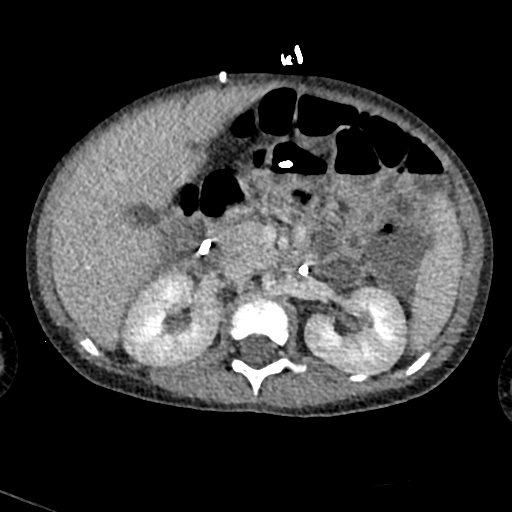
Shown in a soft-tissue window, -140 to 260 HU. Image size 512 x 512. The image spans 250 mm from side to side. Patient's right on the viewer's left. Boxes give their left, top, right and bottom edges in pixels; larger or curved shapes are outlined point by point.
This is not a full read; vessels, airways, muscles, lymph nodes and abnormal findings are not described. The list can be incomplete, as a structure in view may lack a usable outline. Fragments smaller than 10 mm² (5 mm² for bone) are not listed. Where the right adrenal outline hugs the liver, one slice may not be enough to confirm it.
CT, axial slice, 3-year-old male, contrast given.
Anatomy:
Spinal canal: left=240, top=335, right=274, bottom=364
Liver: outline (254, 86) (271, 87) (238, 108) (199, 146) (203, 154) (201, 164) (173, 189) (165, 206) (142, 198) (128, 199) (120, 205) (119, 216) (123, 223) (133, 230) (154, 235) (157, 251) (122, 314) (117, 345) (106, 348) (98, 344) (67, 312) (53, 272) (52, 224) (57, 204) (69, 180) (104, 137) (139, 114) (171, 100) (186, 103) (206, 92)
Gallbladder: left=121, top=200, right=161, bottom=230
Spleen: outline (436, 192) (449, 198) (457, 219) (461, 236) (459, 275) (453, 306) (447, 320) (426, 346) (414, 352) (410, 346) (412, 306) (423, 256) (434, 246) (430, 199)
Pancreas: left=220, top=214, right=275, bottom=268
Duodenum: outline (215, 167) (227, 167) (236, 174) (247, 192) (249, 202) (231, 212) (219, 227) (219, 239) (227, 253) (224, 266) (212, 276) (201, 277) (190, 269) (189, 255) (205, 233) (200, 216) (200, 183) (205, 173)
Small intestine: outline (373, 113) (401, 124) (438, 154) (447, 170) (449, 190) (436, 190) (429, 196) (428, 226) (396, 212) (384, 213) (376, 220) (363, 243) (363, 276) (359, 284) (341, 287) (324, 278) (287, 272) (281, 266) (281, 260) (290, 246) (292, 229) (260, 200) (246, 170) (247, 151) (257, 144) (283, 139) (315, 142) (326, 140) (345, 128) (362, 130)
Large intestine: outline (187, 181) (193, 181) (197, 185) (197, 212) (203, 233) (190, 248) (185, 269) (162, 271) (144, 283) (160, 248) (157, 230) (161, 225) (163, 213) (168, 207) (174, 191); outline (277, 86) (292, 86) (303, 92) (350, 102) (368, 110) (369, 117) (363, 127) (341, 127) (319, 139) (305, 139) (296, 135) (278, 138) (266, 134) (247, 140) (230, 139) (226, 132) (230, 119); outline (390, 214) (426, 226) (432, 236) (432, 245) (421, 256) (409, 302) (381, 287) (370, 275) (366, 264) (367, 238) (379, 219)
Right kidney: outline (172, 271) (187, 274) (195, 292) (207, 291) (215, 295) (217, 329) (209, 344) (187, 361) (171, 365) (144, 363) (132, 357) (122, 344) (124, 321) (140, 292) (159, 276)
Left kidney: outline (365, 287) (378, 288) (391, 294) (397, 300) (406, 323) (405, 346) (398, 359) (387, 369) (371, 374) (346, 371) (322, 360) (312, 352) (304, 337) (306, 321) (316, 313) (329, 317) (333, 329) (340, 336) (371, 328) (373, 321) (370, 314) (350, 304) (350, 295)
Bones: left=82, top=340, right=96, bottom=353; left=232, top=300, right=287, bottom=344; outline (282, 359) (285, 359) (296, 366) (301, 366) (303, 369) (297, 371) (287, 365) (278, 372) (267, 375) (261, 381) (257, 389) (254, 389) (247, 377) (241, 372) (234, 369) (232, 365) (234, 361) (239, 360) (249, 367) (257, 370); left=353, top=375, right=363, bottom=381; left=408, top=354, right=428, bottom=373
Skin surface: left=1, top=319, right=17, bottom=392; outline (222, 70) (266, 70) (281, 75) (321, 74) (378, 92) (422, 120) (455, 153) (471, 175) (485, 205) (491, 228) (491, 284) (471, 346) (459, 364) (431, 390) (388, 407) (327, 417) (188, 409) (139, 399) (90, 381) (58, 352) (46, 336) (28, 290) (26, 238) (34, 205) (48, 175) (60, 157) (93, 124) (121, 104) (159, 86); outline (509, 354) (510, 358) (505, 365) (501, 378) (501, 393) (503, 400) (510, 411) (510, 415) (504, 410) (498, 394) (498, 377) (500, 369) (504, 359)